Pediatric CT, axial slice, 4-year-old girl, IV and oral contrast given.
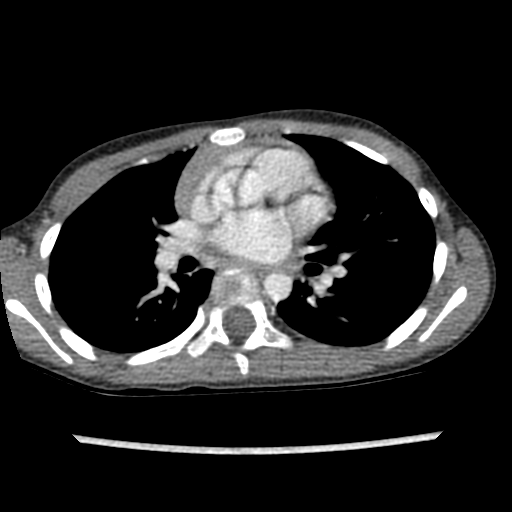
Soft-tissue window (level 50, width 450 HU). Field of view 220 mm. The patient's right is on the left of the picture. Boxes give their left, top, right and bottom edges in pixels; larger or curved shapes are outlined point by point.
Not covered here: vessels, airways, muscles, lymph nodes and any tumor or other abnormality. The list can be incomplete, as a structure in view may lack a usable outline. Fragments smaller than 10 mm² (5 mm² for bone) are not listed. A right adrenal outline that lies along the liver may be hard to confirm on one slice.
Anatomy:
| Organ or tissue | Where |
|---|---|
| Right lung | outline (176, 154) (182, 154) (186, 159) (173, 189) (174, 215) (168, 221) (153, 222) (155, 286) (141, 300) (160, 302) (167, 289) (176, 293) (180, 290) (178, 276) (191, 277) (202, 270) (211, 273) (207, 293) (189, 324) (169, 339) (133, 350) (114, 350) (96, 345) (71, 327) (54, 301) (50, 266) (58, 236) (67, 220) (111, 180) (128, 170) (156, 164) |
| Thymus | outline (251, 134) (277, 136) (296, 144) (304, 152) (301, 153) (282, 146) (255, 145) (244, 147) (225, 155) (216, 161) (198, 180) (189, 199) (187, 216) (182, 218) (176, 207) (176, 189) (182, 172) (194, 155) (201, 148) (209, 144) (229, 145) |
| Heart | outline (252, 147) (280, 148) (299, 153) (316, 171) (327, 197) (327, 212) (314, 230) (291, 256) (273, 264) (219, 250) (202, 236) (191, 217) (192, 201) (202, 180) (229, 156) |
| Spinal canal | outline (236, 305) (244, 306) (252, 313) (254, 317) (254, 328) (250, 335) (245, 338) (232, 338) (227, 335) (222, 329) (222, 318) (224, 314) (230, 308) |
| Esophagus | left=247, top=260, right=265, bottom=275 |
| Left lung | outline (309, 137) (333, 140) (393, 170) (412, 188) (433, 228) (431, 275) (423, 297) (389, 333) (369, 343) (340, 344) (320, 340) (291, 326) (279, 311) (280, 303) (293, 297) (315, 306) (330, 296) (335, 282) (348, 274) (346, 262) (352, 254) (338, 251) (332, 243) (314, 240) (317, 233) (335, 218) (338, 204) (331, 181) (306, 144) |
| Bones | outline (9, 299) (15, 299) (25, 307) (44, 329) (51, 340) (71, 358) (71, 363) (68, 363) (64, 360) (52, 348) (34, 325) (25, 318) (13, 313) (7, 308) (6, 302); left=35, top=274, right=50, bottom=312; left=40, top=224, right=59, bottom=258; left=60, top=328, right=95, bottom=359; outline (199, 308) (201, 308) (204, 315) (203, 323) (178, 352) (144, 364) (133, 365) (128, 363) (128, 361) (135, 355) (165, 344) (180, 335) (194, 321) (198, 314); outline (215, 308) (224, 309) (221, 312) (221, 326) (228, 338) (228, 342) (224, 344) (214, 340) (200, 354) (193, 356) (188, 352) (188, 347) (203, 334) (209, 325) (210, 314); left=210, top=126, right=244, bottom=145; left=235, top=353, right=247, bottom=373; outline (243, 295) (249, 297) (245, 301) (246, 302) (254, 302) (256, 300) (259, 300) (262, 303) (266, 319) (275, 330) (286, 337) (289, 343) (287, 346) (283, 347) (260, 345) (252, 349) (247, 349) (244, 347) (247, 339) (256, 328) (256, 321) (251, 310) (240, 300) (237, 300) (238, 297); outline (349, 141) (361, 144) (381, 154) (387, 161) (383, 163) (369, 157) (349, 145) (347, 143); outline (420, 308) (424, 308) (426, 310) (426, 313) (417, 327) (397, 345) (390, 348) (386, 348) (388, 338) (390, 335); left=419, top=188, right=437, bottom=216; outline (462, 286) (466, 289) (465, 298) (442, 319) (423, 341) (420, 341) (420, 336) (432, 324) (453, 294); left=433, top=242, right=447, bottom=281 |
| Skin surface | outline (286, 109) (338, 112) (384, 128) (420, 156) (478, 228) (493, 259) (495, 286) (484, 316) (460, 343) (423, 365) (364, 381) (298, 389) (243, 391) (100, 390) (50, 373) (22, 354) (1, 305) (4, 301) (0, 282) (1, 229) (31, 210) (65, 166) (100, 144) (135, 132) |